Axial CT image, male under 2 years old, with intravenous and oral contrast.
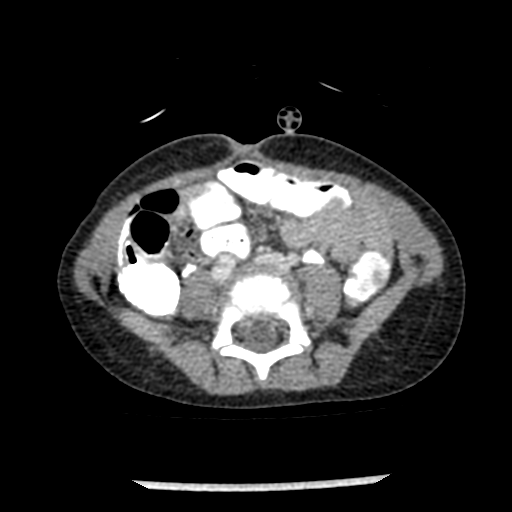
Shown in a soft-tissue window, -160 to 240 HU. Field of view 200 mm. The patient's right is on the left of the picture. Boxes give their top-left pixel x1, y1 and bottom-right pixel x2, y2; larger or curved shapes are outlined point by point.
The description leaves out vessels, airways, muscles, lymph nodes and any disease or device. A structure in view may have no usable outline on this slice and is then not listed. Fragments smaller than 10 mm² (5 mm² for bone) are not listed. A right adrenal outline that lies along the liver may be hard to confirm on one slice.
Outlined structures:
Small intestine: outline [195, 182, 202, 183, 204, 188, 188, 197, 185, 203, 197, 227, 199, 247, 205, 256, 204, 260, 180, 263, 169, 247, 160, 258, 142, 252, 129, 231, 134, 216, 143, 208, 138, 196, 156, 188, 181, 187]; outline [350, 188, 369, 192, 387, 208, 393, 225, 393, 261, 373, 247, 365, 247, 351, 263, 344, 264, 330, 259, 314, 247, 290, 249, 285, 246, 278, 227, 281, 214, 309, 219, 333, 196, 338, 196, 344, 209, 349, 212, 355, 206]; 14.9 cm²
Large intestine: outline [136, 201, 140, 203, 141, 209, 129, 222, 128, 233, 131, 240, 144, 255, 161, 260, 179, 278, 180, 297, 177, 310, 167, 319, 156, 319, 143, 313, 128, 302, 118, 288, 116, 268, 120, 231, 127, 210]; outline [245, 158, 309, 180, 335, 180, 349, 190, 353, 207, 347, 210, 343, 200, 335, 194, 310, 217, 303, 217, 251, 201, 233, 191, 250, 235, 249, 256, 242, 260, 234, 253, 219, 251, 210, 257, 200, 246, 198, 226, 186, 201, 202, 192, 205, 189, 203, 181, 211, 179, 219, 169]; outline [366, 248, 377, 250, 390, 260, 392, 265, 391, 276, 385, 286, 376, 294, 363, 303, 349, 308, 344, 303, 342, 295, 344, 278, 348, 268]; 21.1 cm²
Bones: outline [259, 274, 277, 277, 286, 286, 289, 292, 286, 301, 296, 305, 300, 323, 309, 340, 299, 353, 287, 355, 271, 364, 264, 379, 259, 377, 256, 368, 245, 359, 222, 355, 220, 347, 217, 349, 213, 347, 224, 309, 232, 304, 230, 293, 234, 286, 244, 278] with a hole [261, 310, 274, 311, 286, 320, 290, 325, 290, 339, 288, 344, 276, 350, 256, 354, 231, 342, 230, 326, 245, 313]
Skin surface: outline [281, 132, 318, 136, 363, 155, 412, 188, 444, 220, 457, 244, 465, 279, 463, 318, 450, 351, 434, 370, 414, 385, 390, 395, 353, 401, 253, 409, 206, 407, 158, 397, 123, 383, 85, 350, 68, 321, 57, 283, 58, 267, 66, 244, 104, 188, 150, 151, 194, 134, 223, 134, 251, 144]